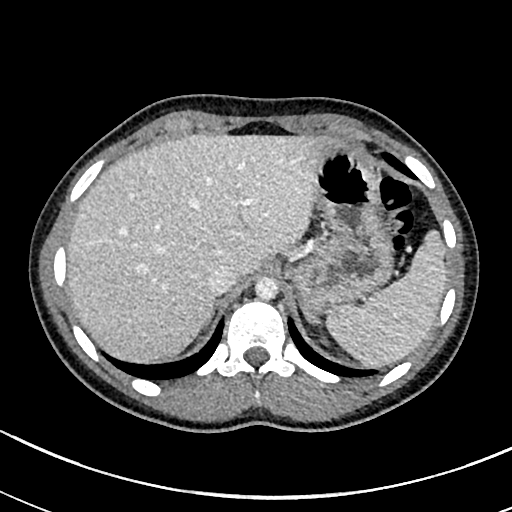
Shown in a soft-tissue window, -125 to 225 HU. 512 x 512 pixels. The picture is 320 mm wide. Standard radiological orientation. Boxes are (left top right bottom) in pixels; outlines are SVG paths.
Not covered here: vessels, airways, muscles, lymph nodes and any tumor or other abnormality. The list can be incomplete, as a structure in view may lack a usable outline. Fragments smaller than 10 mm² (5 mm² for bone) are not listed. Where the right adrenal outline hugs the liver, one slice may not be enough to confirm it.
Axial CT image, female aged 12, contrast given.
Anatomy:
| Organ or tissue | Where |
|---|---|
| Liver | outline M196 134L321 135L333 136L340 141L324 154L315 170L311 183V214L301 235L217 296L197 333L179 352L153 362L120 359L108 353L94 339L74 305L67 271L72 221L90 186L116 161L150 144Z; 157.9 cm² |
| Right lung | outline M219 326L221 327V335L209 358L196 369L184 375H178L176 377H163L160 379H155L153 377H139L121 369L113 362L119 361L126 364H137L139 366H157L159 364H172L174 362H181L195 354H198L212 339Z; 5.6 cm² |
| Right adrenal gland | outline M217 299L218 304L215 314L207 330L203 333L201 331L202 327L213 311L215 301Z |
| Spinal canal | (245 346 268 366) |
| Pancreas | (283 241 304 257) |
| Left lung | outline M291 322L302 340L316 354H318L322 358L344 368L368 372L366 374L361 375H339L337 373H333L331 371H328L315 365L300 352L298 346L294 342L290 334L289 324Z; (385 155 410 174); 4.0 cm² |
| Stomach | outline M339 147L355 151L369 164L394 272L385 284L368 295L317 313L302 296L293 271L295 264L332 235L329 220L315 207L314 184L325 157Z; 40.8 cm² |
| Left adrenal gland | outline M296 295L302 304L312 314L321 318V325H315L311 323L304 316L297 301Z |
| Left kidney | (320 335 332 347) |
| Spleen | outline M432 228L441 236L445 255L444 290L433 323L421 343L401 360L379 367L365 366L337 342L325 319L333 312L360 305L401 277L409 269L425 233Z; 32.7 cm² |
| Large intestine | (376 172 415 252); 8.7 cm² |
| Bones | (54 248 66 285); outline M99 161H102V164L96 176L82 193L72 200L70 198L71 193L78 180L92 165Z; outline M74 326H77L92 343L97 356L96 360L89 356L78 343L74 335Z; (132 379 159 395); outline M251 302L267 304L279 314L284 331L282 357L290 343L305 360L333 374L338 380L324 382L288 359L286 361L294 367L288 376L271 370L261 372L260 367L270 358L269 352L261 345H253L242 354L253 371L241 370L227 376L215 368L209 373L199 375L198 370L210 359L220 344L227 347L224 361L230 358V346L227 342L229 323L236 310Z; outline M406 362H408L410 366L404 374L385 385H380L384 377L390 371L395 367Z; outline M408 156L420 162L427 169L432 177L434 183L433 187L426 185L408 166L406 163V158Z; outline M451 289L453 290L455 296L454 304L447 319L445 322L442 323L440 317L441 308L446 294Z; (443 220 456 247) |
| Skin surface | outline M186 94L250 98L322 96L347 100L389 118L439 165L471 220L479 257V280L463 340L452 360L429 386L394 409L344 429L309 432L255 425L217 433H198L154 423L112 405L89 389L65 365L44 332L30 290L28 259L38 217L71 166L103 136L142 108L165 98Z |